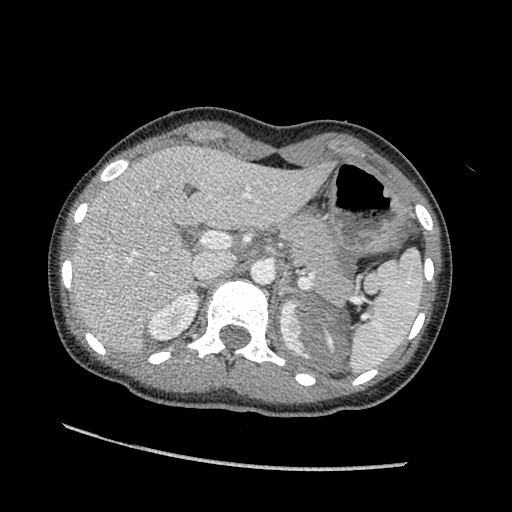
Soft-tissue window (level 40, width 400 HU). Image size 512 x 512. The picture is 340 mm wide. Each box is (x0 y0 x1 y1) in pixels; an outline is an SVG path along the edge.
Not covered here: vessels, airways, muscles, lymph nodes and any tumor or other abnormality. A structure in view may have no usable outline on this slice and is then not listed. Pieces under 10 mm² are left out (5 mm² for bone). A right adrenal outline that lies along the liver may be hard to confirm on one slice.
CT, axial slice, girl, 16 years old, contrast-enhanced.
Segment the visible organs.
[{"structure": "liver", "location": ["outline M173 146L210 148L253 164L286 170H302L329 160L338 163L304 206L264 231L179 223L175 231L184 248L193 254L191 273L197 285L151 314L143 328L140 349L130 353L119 352L109 348L89 330L76 306L73 291L76 239L90 206L110 183L146 156Z"]},
{"structure": "right kidney", "location": ["(147 293 199 341)"]},
{"structure": "gallbladder", "location": ["(178 225 200 244)"]},
{"structure": "spinal canal", "location": ["(219 325 251 348)"]},
{"structure": "left adrenal gland", "location": ["outline M284 269H286L287 272V284L295 288L297 292L286 293L279 298L278 282Z"]},
{"structure": "pancreas", "location": ["outline M301 213L310 214L324 223L339 252L342 266L353 283V292L345 299L341 307L332 304L315 289L312 284L313 275L298 266L288 238L280 229L281 223Z"]},
{"structure": "left kidney", "location": ["(280 300 334 360)"]},
{"structure": "stomach", "location": ["outline M346 161H352L374 173L404 200L410 221L407 235L400 246L381 252L357 253L337 244L328 218V197L336 169Z"]},
{"structure": "spleen", "location": ["outline M410 247L417 248L422 268V289L415 319L390 355L367 370L354 372L350 363L356 330L367 318L369 305L382 293L380 289L372 294L367 293L364 280L384 262L399 261Z"]},
{"structure": "skeleton", "location": ["(62 260 72 288)", "(74 203 87 222)", "(86 333 105 354)", "(101 160 127 180)", "(148 351 170 364)", "outline M235 281L256 287L265 296L268 313L264 333L266 345L284 360L283 365L272 361L250 360L243 354L236 353V350L250 342L251 335L244 326L234 323H227L220 328L218 335L224 347L218 352L207 353L200 357L196 349L188 346L206 332L207 311L216 290L227 282Z", "(295 373 315 385)", "(353 369 377 385)", "(409 313 424 338)", "(416 205 432 230)", "(424 258 434 280)"]},
{"structure": "outer skin contour", "location": ["outline M197 106L225 108L278 126L313 120H341L362 126L393 145L426 183L439 206L449 237V301L426 359L411 379L386 400L363 409L293 418L168 407L141 399L120 385L92 374L78 364L64 347L56 329L48 291L50 239L64 202L78 181L125 136L160 116Z"]}]